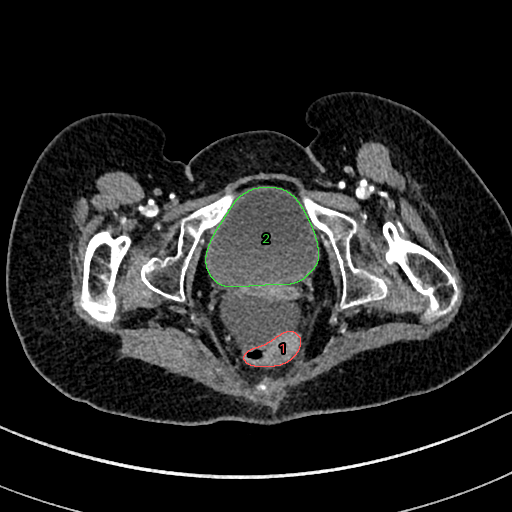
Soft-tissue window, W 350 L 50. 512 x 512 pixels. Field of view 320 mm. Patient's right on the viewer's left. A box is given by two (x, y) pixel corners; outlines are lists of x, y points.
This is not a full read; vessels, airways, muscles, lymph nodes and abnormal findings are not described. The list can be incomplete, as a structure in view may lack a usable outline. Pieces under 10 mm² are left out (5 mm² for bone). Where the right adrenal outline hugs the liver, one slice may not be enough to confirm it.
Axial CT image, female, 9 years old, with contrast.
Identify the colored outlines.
1: rectum
2: urinary bladder
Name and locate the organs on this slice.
[{"structure": "urinary bladder", "location": ["outline (258, 187) (281, 188) (296, 198) (315, 234) (317, 263) (303, 279) (290, 284) (221, 285) (206, 268) (208, 245) (234, 201)"]},
{"structure": "rectum", "location": ["outline (286, 331) (293, 331) (300, 337) (299, 349) (290, 360) (280, 365) (274, 366) (254, 366) (245, 362) (243, 356) (248, 350) (263, 345)"]},
{"structure": "uterus and cervix", "location": ["outline (272, 285) (291, 286) (298, 290) (299, 295) (292, 298) (270, 298) (259, 296) (256, 294) (257, 287)"]},
{"structure": "right proximal femur", "location": ["outline (104, 231) (108, 232) (112, 238) (124, 234) (130, 239) (129, 247) (119, 265) (113, 287) (116, 298) (115, 316) (108, 323) (94, 319) (80, 304) (86, 248) (95, 235)"]},
{"structure": "left proximal femur", "location": ["outline (389, 221) (395, 225) (404, 241) (426, 249) (452, 276) (457, 286) (458, 299) (455, 307) (448, 313) (432, 313) (429, 309) (429, 297) (415, 289) (397, 263) (387, 262) (386, 253) (389, 246) (382, 227)"]},
{"structure": "other bones", "location": ["outline (226, 196) (231, 198) (227, 210) (216, 224) (202, 232) (189, 258) (182, 284) (183, 298) (173, 299) (151, 289) (142, 280) (142, 267) (153, 258) (156, 258) (157, 261) (175, 258) (178, 255) (178, 241) (184, 217) (190, 216) (199, 209)", "outline (306, 199) (323, 208) (342, 214) (355, 223) (353, 236) (347, 242) (351, 264) (355, 269) (382, 280) (386, 287) (383, 296) (347, 307) (343, 305) (342, 284) (344, 279) (338, 265) (334, 246) (329, 235) (311, 220) (304, 202)"]},
{"structure": "skin surface", "location": ["outline (341, 91) (376, 94) (420, 113) (467, 160) (510, 217) (511, 329) (482, 360) (449, 383) (423, 395) (369, 409) (314, 415) (275, 426) (232, 422) (206, 426) (167, 425) (112, 415) (66, 397) (33, 367) (22, 348) (8, 309) (8, 241) (28, 176) (44, 148) (62, 129) (96, 113) (134, 114) (160, 128) (171, 157) (186, 160) (216, 140) (241, 132) (268, 130) (305, 141) (311, 133) (307, 121) (310, 106) (322, 96)"]}]